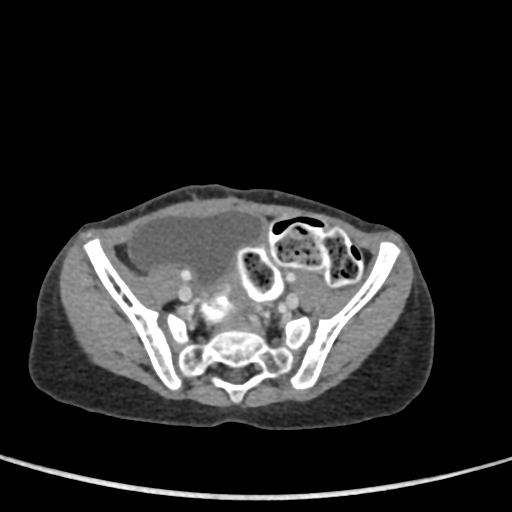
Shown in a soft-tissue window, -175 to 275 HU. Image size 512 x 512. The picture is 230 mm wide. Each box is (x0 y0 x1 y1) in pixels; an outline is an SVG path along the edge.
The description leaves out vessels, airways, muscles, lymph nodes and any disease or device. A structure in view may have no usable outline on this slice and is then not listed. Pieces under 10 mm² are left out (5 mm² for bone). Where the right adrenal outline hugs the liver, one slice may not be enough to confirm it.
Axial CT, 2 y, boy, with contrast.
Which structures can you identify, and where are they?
[{"structure": "urinary bladder", "location": ["outline M228 207L260 214L268 229L263 243L243 246L236 251L235 271L224 283L202 289L196 284L192 271L184 265L170 264L155 271H144L129 258L128 240L141 222L165 214H203Z"]},
{"structure": "large intestine", "location": ["outline M288 214L322 218L348 233L363 254L361 279L354 284L330 288L316 271L285 268L282 271L284 288L277 297L262 302L250 313L207 327L200 317L201 302L235 276L238 251L260 247L266 241L270 222Z"]},
{"structure": "bones", "location": ["outline M92 240L99 242L112 267L136 299L144 307L157 314V325L165 338L173 369L180 382L178 387L170 388L158 375L134 325L104 286L85 249L86 244Z", "(168 315 186 342)", "outline M300 318H305L309 322V332L298 347L288 349L293 357L291 366L280 375L263 378L249 387L239 399L235 400L225 389L218 386L215 380L235 385L244 384L263 371L257 362L231 365L213 361L198 374L185 373L180 366L181 353L187 346L207 344L225 332L251 333L258 336L266 346L286 348L288 346L286 326L289 322Z", "outline M384 242H389L398 249L389 273L375 293L341 328L315 381L308 387L296 388L292 379L299 370L307 349L315 339L319 323L337 314L359 291L370 275L378 257L380 246Z"]},
{"structure": "skin surface", "location": ["outline M198 184L286 192L386 226L406 242L425 280L434 313V349L429 375L407 405L376 419L320 429L272 431L241 425L182 427L94 413L60 402L37 386L30 373L29 348L38 295L52 262L66 242L91 222L170 190Z"]}]